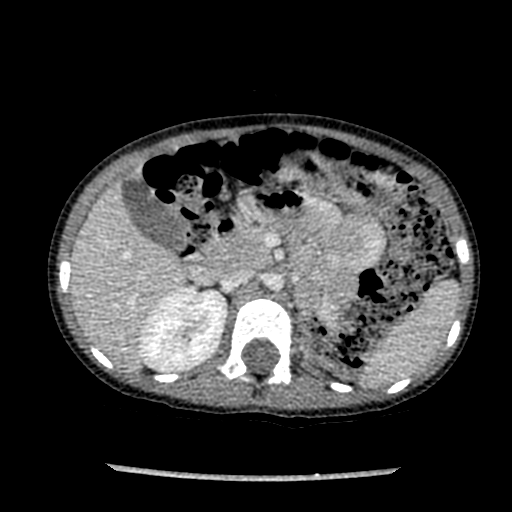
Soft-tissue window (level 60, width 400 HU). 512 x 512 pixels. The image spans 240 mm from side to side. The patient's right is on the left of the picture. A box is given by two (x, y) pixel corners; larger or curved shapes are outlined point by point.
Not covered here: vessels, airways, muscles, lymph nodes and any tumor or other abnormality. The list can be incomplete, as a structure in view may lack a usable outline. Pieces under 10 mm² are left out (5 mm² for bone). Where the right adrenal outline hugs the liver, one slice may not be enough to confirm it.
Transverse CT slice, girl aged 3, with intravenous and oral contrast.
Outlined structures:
| Organ or tissue | Where |
|---|---|
| Spinal canal | (241, 338)-(279, 375) |
| Liver | outline (116, 180) (121, 205) (131, 228) (171, 255) (186, 280) (184, 286) (159, 297) (147, 311) (137, 331) (135, 344) (142, 368) (133, 372) (117, 369) (84, 334) (70, 297) (74, 241) (96, 200) |
| Gallbladder | outline (127, 177) (134, 177) (142, 181) (150, 194) (175, 215) (179, 224) (177, 241) (182, 248) (181, 251) (175, 252) (166, 249) (135, 227) (131, 222) (122, 195) (122, 180) |
| Spleen | outline (445, 279) (457, 283) (458, 306) (435, 358) (421, 371) (384, 387) (372, 390) (362, 387) (359, 383) (360, 374) (387, 336) (410, 317) (431, 291) |
| Stomach | outline (306, 153) (320, 154) (382, 180) (391, 192) (389, 206) (380, 212) (372, 210) (353, 212) (332, 197) (302, 187) (292, 175) (291, 164) (294, 158) |
| Pancreas | (228, 228)-(273, 267) |
| Duodenum | outline (227, 209) (233, 213) (237, 220) (237, 223) (228, 239) (221, 257) (211, 261) (205, 260) (201, 256) (202, 248) (211, 239) (214, 221) (222, 212) |
| Small intestine | outline (254, 190) (302, 191) (329, 200) (345, 212) (375, 216) (383, 234) (381, 249) (371, 263) (362, 265) (357, 271) (354, 292) (337, 305) (334, 326) (327, 325) (313, 311) (297, 308) (285, 245) (278, 231) (271, 225) (262, 225) (254, 230) (240, 228) (240, 215) (235, 206) (237, 196) |
| Large intestine | outline (268, 126) (302, 130) (318, 137) (334, 136) (352, 144) (355, 149) (401, 164) (436, 201) (453, 239) (457, 274) (436, 280) (417, 306) (390, 326) (350, 381) (316, 360) (302, 333) (301, 320) (307, 313) (327, 329) (333, 329) (340, 323) (341, 307) (358, 294) (356, 280) (359, 274) (364, 268) (373, 266) (382, 252) (386, 238) (378, 217) (394, 204) (394, 187) (390, 182) (321, 151) (300, 151) (288, 160) (287, 186) (243, 189) (228, 177) (231, 197) (217, 201) (207, 239) (194, 253) (182, 256) (186, 248) (181, 239) (180, 218) (154, 194) (140, 173) (141, 163) (151, 154) (169, 154) (185, 143) (208, 137) (224, 140) |
| Right kidney | outline (189, 286) (197, 291) (213, 289) (225, 299) (226, 314) (217, 349) (209, 360) (191, 369) (169, 373) (155, 371) (143, 362) (138, 350) (142, 325) (161, 298) |
| Skeleton | (59, 261)-(69, 290); (91, 348)-(112, 367); (155, 374)-(177, 382); outline (256, 299) (268, 299) (275, 302) (286, 312) (290, 320) (289, 337) (291, 341) (288, 365) (290, 380) (288, 383) (283, 381) (270, 383) (268, 381) (274, 375) (273, 370) (279, 361) (280, 354) (277, 347) (267, 337) (253, 337) (244, 345) (240, 357) (246, 367) (241, 375) (230, 379) (220, 369) (230, 355) (232, 334) (239, 309) (247, 302); (331, 382)-(350, 392); (388, 379)-(409, 393); (447, 321)-(459, 345); (456, 239)-(468, 262) |
| Outer skin contour | outline (253, 114) (322, 116) (375, 130) (423, 154) (442, 170) (456, 189) (471, 221) (479, 254) (477, 305) (461, 352) (443, 376) (421, 394) (386, 409) (341, 417) (288, 418) (186, 411) (137, 399) (113, 389) (87, 369) (65, 341) (50, 303) (48, 254) (62, 208) (82, 178) (117, 149) (158, 130) (200, 119) |